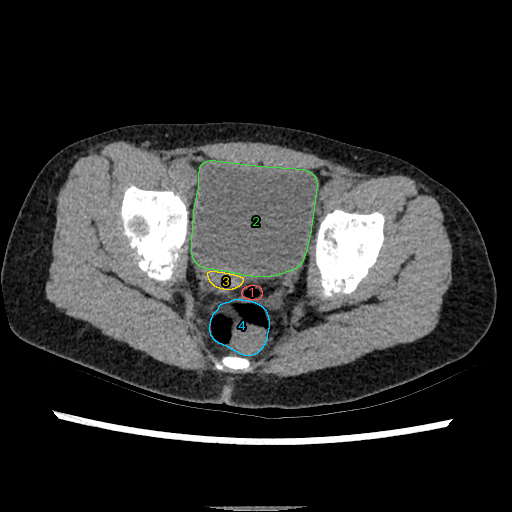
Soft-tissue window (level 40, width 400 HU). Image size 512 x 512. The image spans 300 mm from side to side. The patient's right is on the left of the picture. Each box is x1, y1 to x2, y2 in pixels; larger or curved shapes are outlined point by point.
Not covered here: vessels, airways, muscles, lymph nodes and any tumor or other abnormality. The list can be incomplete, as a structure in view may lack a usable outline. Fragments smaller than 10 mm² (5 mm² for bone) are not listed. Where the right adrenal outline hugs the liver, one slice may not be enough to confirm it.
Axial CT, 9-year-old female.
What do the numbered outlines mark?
1: large intestine
2: urinary bladder
3: uterus and cervix
4: rectum
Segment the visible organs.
Large intestine: x1=241 y1=285 x2=262 y2=299. Urinary bladder: outline [209, 160, 303, 169, 315, 176, 317, 188, 311, 232, 304, 258, 296, 268, 277, 275, 250, 276, 204, 268, 193, 260, 191, 234, 198, 172, 200, 165]; 43.3 cm². The rectum is at outline [233, 299, 255, 302, 267, 312, 269, 319, 267, 339, 263, 347, 255, 354, 243, 355, 238, 353, 218, 343, 210, 335, 209, 324, 212, 314, 220, 304]; 9.2 cm². The uterus and cervix are at x1=207 y1=271 x2=243 y2=289; 1.8 cm². The bones are at outline [132, 186, 146, 191, 170, 191, 178, 196, 185, 206, 187, 213, 185, 238, 178, 248, 179, 258, 171, 262, 173, 265, 171, 274, 167, 279, 151, 277, 141, 269, 138, 263, 144, 257, 138, 253, 136, 246, 130, 244, 132, 237, 125, 233, 121, 213, 122, 202, 125, 192]; x1=223 y1=357 x2=248 y2=369; outline [336, 210, 349, 214, 368, 215, 375, 212, 381, 214, 384, 219, 383, 241, 374, 263, 352, 291, 342, 293, 331, 289, 331, 294, 327, 295, 316, 262, 316, 245, 322, 222, 328, 214]. Skin surface: outline [213, 122, 292, 128, 382, 152, 413, 165, 448, 189, 475, 221, 495, 281, 495, 310, 478, 343, 457, 361, 387, 391, 352, 403, 289, 411, 240, 409, 165, 397, 23, 341, 14, 331, 1, 297, 1, 255, 26, 195, 43, 167, 67, 146, 115, 128, 137, 124].